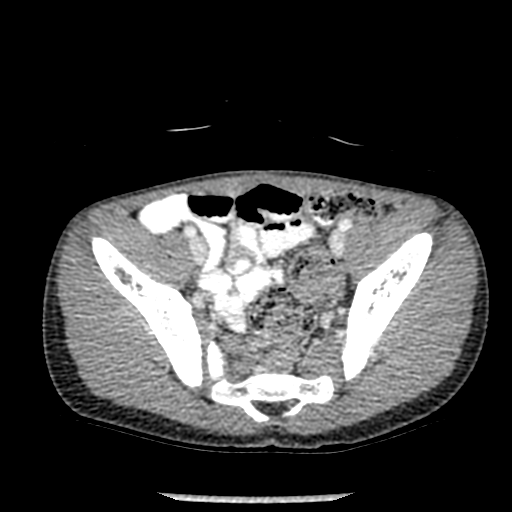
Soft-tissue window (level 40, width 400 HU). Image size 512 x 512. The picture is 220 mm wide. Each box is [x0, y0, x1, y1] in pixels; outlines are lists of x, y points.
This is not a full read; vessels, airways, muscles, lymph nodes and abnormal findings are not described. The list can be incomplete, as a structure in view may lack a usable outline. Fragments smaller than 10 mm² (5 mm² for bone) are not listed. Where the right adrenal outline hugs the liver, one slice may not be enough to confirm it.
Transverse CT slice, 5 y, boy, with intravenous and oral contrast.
Structures:
- Small intestine: outline 258,181 275,182 303,193 304,211 316,233 311,241 287,250 277,260 282,268 282,281 267,285 251,300 245,316 247,329 239,333 225,327 204,309 196,281 208,251 199,227 185,221 164,233 155,234 148,231 137,217 144,206 171,194 230,190
- Large intestine: outline 322,190 345,190 367,195 375,198 380,206 379,212 372,217 340,218 327,234 327,247 346,268 345,293 338,304 319,314 315,330 295,365 289,368 253,366 237,369 232,361 230,345 249,330 248,312 256,298 266,289 284,283 286,255 316,239 318,227 307,213 306,196
- Skeleton: outline 95,238 106,240 138,270 149,275 151,280 169,285 182,296 191,311 201,340 202,379 199,385 190,386 178,376 146,319 106,277 93,252 92,242; [207, 341, 222, 379]; outline 264,373 287,374 303,380 314,380 321,376 328,376 333,384 332,395 324,403 313,401 305,403 295,414 289,412 301,401 297,397 271,401 251,399 249,401 251,405 268,418 264,421 255,420 238,405 218,402 211,396 212,387 223,379 233,386 252,376; outline 420,233 427,233 432,242 422,272 377,342 371,346 372,354 367,357 363,367 346,379 341,358 347,343 349,309 358,283 385,262 403,243
- Outer skin contour: outline 223,171 320,172 423,192 455,207 477,238 489,287 489,315 484,342 470,375 460,389 435,412 410,425 356,443 313,449 224,448 186,444 96,421 67,405 50,377 42,337 46,275 62,231 78,212 101,199 163,182